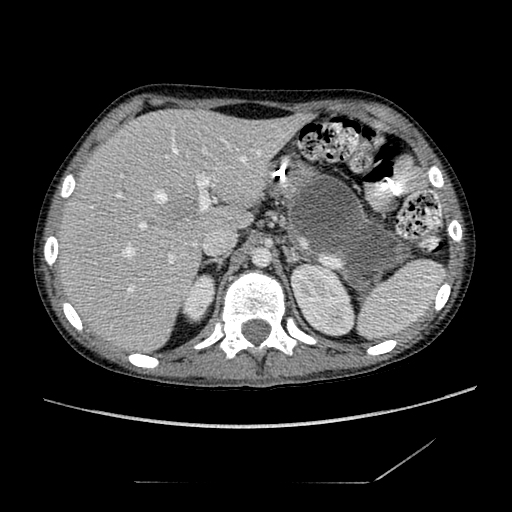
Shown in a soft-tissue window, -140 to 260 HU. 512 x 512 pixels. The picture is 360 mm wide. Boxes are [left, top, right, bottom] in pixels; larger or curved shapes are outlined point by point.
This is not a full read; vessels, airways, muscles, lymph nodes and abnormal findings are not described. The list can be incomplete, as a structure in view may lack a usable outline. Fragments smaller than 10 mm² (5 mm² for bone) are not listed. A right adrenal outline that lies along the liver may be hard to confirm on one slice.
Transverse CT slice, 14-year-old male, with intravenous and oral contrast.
Outlined structures:
Liver: outline 166,109 206,110 254,121 300,113 317,115 299,128 267,164 258,198 250,208 253,221 237,231 235,245 220,254 201,253 165,342 151,351 136,351 99,336 69,301 60,278 59,234 74,188 98,149 128,122
Right kidney: [183, 273, 216, 324]
Right adrenal gland: [204, 256, 223, 273]
Spinal canal: [242, 320, 269, 342]
Stomach: [264, 156, 317, 196]
Left adrenal gland: outline 283,245 286,245 298,255 311,260 294,261 290,268 287,270 287,261 284,252 281,248 281,246
Pancreas: outline 319,175 333,177 346,185 359,201 364,218 387,230 405,247 401,261 388,269 370,289 356,289 342,275 344,265 339,259 315,251 311,243 290,224 292,197 305,183
Left kidney: outline 301,264 324,266 334,271 340,279 349,298 354,320 352,327 345,334 326,335 312,327 303,315 294,298 290,279 292,271
Large intestine: outline 328,114 343,114 384,132 371,162 358,175 341,161 321,165 303,157 299,151 296,140 298,132 313,120; outline 428,187 434,189 439,195 445,225 443,248 434,255 424,253 410,246 395,231 395,218 404,199 413,192
Spleen: outline 419,259 437,262 445,269 439,287 424,312 410,325 393,334 375,338 361,336 357,330 357,319 368,295 405,265
Small intestine: outline 388,139 395,140 413,157 413,164 422,168 429,184 399,195 397,198 399,206 394,211 379,212 366,202 361,176 372,165 377,151
Skeleton: [44, 236, 58, 264]; [61, 175, 75, 197]; outline 65,303 68,303 75,310 81,321 81,329 75,327 66,317 63,310 63,305; [129, 353, 157, 368]; outline 218,323 221,327 222,335 208,346 196,348 196,345 204,341 213,333 216,324; outline 250,273 267,276 280,286 284,306 280,325 284,332 289,337 292,336 287,327 288,320 291,319 300,331 315,340 314,343 306,343 294,337 295,344 291,354 273,346 265,345 261,348 260,345 270,334 271,326 268,321 253,317 243,322 240,327 242,335 252,344 252,347 248,346 232,357 227,357 220,346 226,336 225,322 222,318 225,297 236,280; [368, 340, 396, 355]; [428, 167, 443, 187]; [435, 284, 450, 309]; [448, 220, 461, 240]
Outer skin contour: outline 160,83 260,90 349,88 386,98 410,115 453,169 469,207 475,236 469,284 457,311 441,333 418,353 357,377 288,387 261,387 261,391 173,387 109,371 78,354 52,322 38,292 32,253 40,209 62,162 95,118 126,92